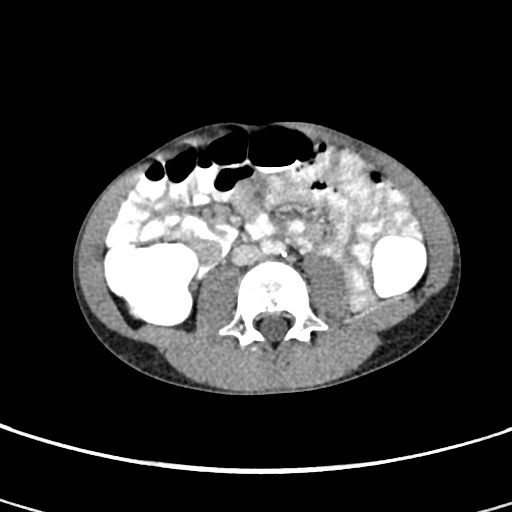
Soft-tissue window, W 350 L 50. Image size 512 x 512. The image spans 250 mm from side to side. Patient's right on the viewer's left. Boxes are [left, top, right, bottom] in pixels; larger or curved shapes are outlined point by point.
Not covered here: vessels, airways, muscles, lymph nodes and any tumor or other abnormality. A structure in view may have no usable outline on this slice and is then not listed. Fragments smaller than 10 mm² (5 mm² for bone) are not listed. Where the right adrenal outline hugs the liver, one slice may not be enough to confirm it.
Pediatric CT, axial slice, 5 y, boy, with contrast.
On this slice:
Large intestine at outline 240,124 292,126 306,132 317,148 307,162 272,173 262,171 249,162 220,166 213,162 204,148 199,149 195,170 187,180 189,206 181,220 198,260 190,282 191,310 173,325 157,325 134,317 126,304 111,292 104,278 106,236 118,209 148,161 167,156 186,144 205,142 229,126; [367, 168, 385, 184]; outline 385,235 409,237 422,242 426,251 426,264 420,278 410,289 398,295 381,297 374,288 371,257 375,243. Small intestine at outline 315,135 344,144 372,162 375,165 367,168 365,175 374,186 382,184 389,175 404,193 421,227 422,240 385,233 374,241 369,259 376,303 366,311 352,312 342,265 326,255 301,248 284,235 254,241 246,232 239,233 221,262 197,279 199,256 182,224 186,215 190,213 203,220 216,218 239,228 243,223 242,216 226,204 191,205 188,181 197,169 199,151 205,150 209,159 220,168 248,163 261,172 276,174 307,164 319,146. Bones at outline 263,262 282,263 299,275 307,291 309,309 327,327 325,329 313,329 306,341 294,337 286,339 286,334 294,325 296,318 282,309 265,310 254,316 252,326 260,333 260,340 242,345 235,335 220,333 220,330 228,326 235,317 241,280. Skin surface: outline 223,122 249,125 303,122 332,128 390,154 431,189 455,230 461,271 449,314 422,345 380,369 328,387 293,393 224,395 189,389 151,377 119,359 94,334 78,303 72,275 78,233 94,201 121,172 169,142 198,128.